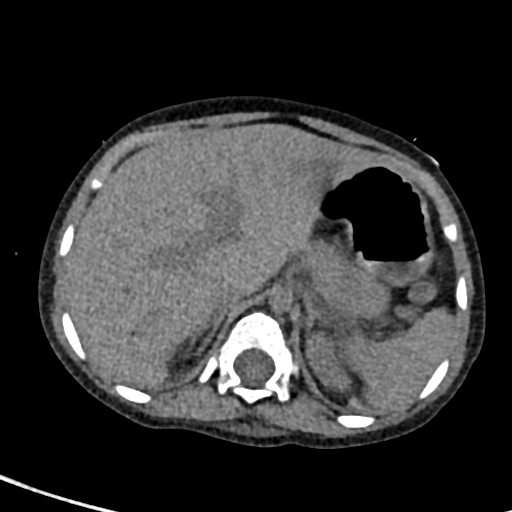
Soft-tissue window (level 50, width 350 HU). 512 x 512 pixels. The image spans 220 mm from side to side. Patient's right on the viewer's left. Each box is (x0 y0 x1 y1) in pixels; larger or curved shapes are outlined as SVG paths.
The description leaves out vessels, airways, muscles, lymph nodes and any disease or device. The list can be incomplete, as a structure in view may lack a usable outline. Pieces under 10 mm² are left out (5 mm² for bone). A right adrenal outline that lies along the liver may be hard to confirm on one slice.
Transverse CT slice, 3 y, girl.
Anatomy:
[{"structure": "liver", "location": ["outline M266 124L297 128L332 142L372 152L375 157L328 179L317 204L318 216L306 243L294 251L270 278L218 309L181 341L169 356L165 377L160 384L145 388L101 378L88 361L66 298V275L74 243L96 196L131 157L146 148L173 140Z"], "area": "area 84.0 cm²"},
{"structure": "right adrenal", "location": ["outline M220 314H223L224 317L216 328L202 353L199 355H196L194 353L213 328L212 326L205 329L198 336L193 344L191 355L183 356L192 336L205 324Z"], "area": "area 1.0 cm²"},
{"structure": "vertebral canal", "location": ["outline M248 349H258L263 351L270 357L273 362L274 367L272 373L265 381L261 383L253 384L245 382L234 369L235 359L238 355Z"]},
{"structure": "left adrenal", "location": ["(303 293 314 331)"]},
{"structure": "left kidney", "location": ["outline M315 330L320 331L326 336L350 376L352 385L347 390L340 392L327 388L319 380L308 363L305 354V339L308 333Z"], "area": "area 3.2 cm²"},
{"structure": "pancreas", "location": ["outline M315 240L331 246L353 265L387 288L389 302L379 317L368 320L345 317L320 295L306 265L308 248Z"], "area": "area 7.4 cm²"},
{"structure": "stomach", "location": ["outline M372 164H383L399 171L420 189L427 203L434 258L429 268L408 285L388 283L358 264L353 257L349 227L342 222L328 221L320 210V203L332 179Z"], "area": "area 17.6 cm²"},
{"structure": "spleen", "location": ["outline M434 309H445L455 319L456 331L449 354L406 407L395 412L372 407L366 400L365 384L342 360L339 341L343 337L374 341L394 338L408 331L426 312Z"], "area": "area 12.7 cm²"},
{"structure": "large bowel", "location": ["outline M429 275L434 279L437 285L438 292L436 296L414 322L406 323L401 321L396 316L394 308L396 306L407 304V291L421 279Z"], "area": "area 2.2 cm²"},
{"structure": "bone", "location": ["(60 226 73 254)", "(63 314 83 357)", "(117 386 149 402)", "(200 358 216 381)", "outline M254 313H261L276 322L283 344L290 355L294 368L285 382L286 399H280L275 390H270L269 395L248 401L234 391L235 388L267 389L266 383L275 372V363L273 358L258 345L244 348L234 358L232 367L239 378V383L228 386L223 392H220L219 385L216 383L221 373L222 348L237 324L243 318Z", "(338 415 372 427)", "(421 362 447 397)", "(444 225 455 239)", "(456 278 466 308)"]},
{"structure": "body surface (skin)", "location": ["outline M234 95L273 96L318 104L387 129L426 152L456 193L473 229L481 259L485 290L484 334L475 361L457 391L420 427L392 439L335 449L248 446L189 431L147 427L124 417L91 395L72 377L52 349L39 313L40 259L56 209L79 170L113 133L148 112L191 100Z"]}]